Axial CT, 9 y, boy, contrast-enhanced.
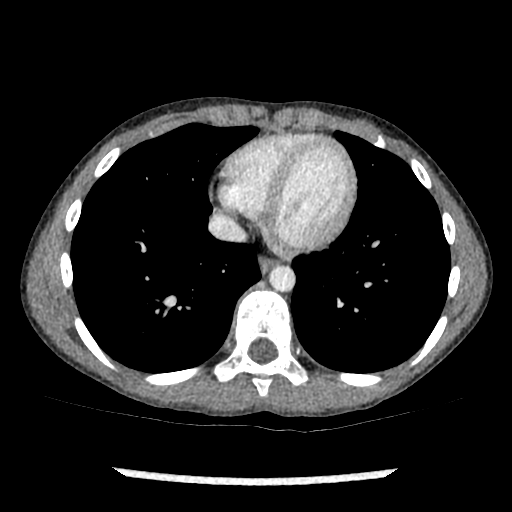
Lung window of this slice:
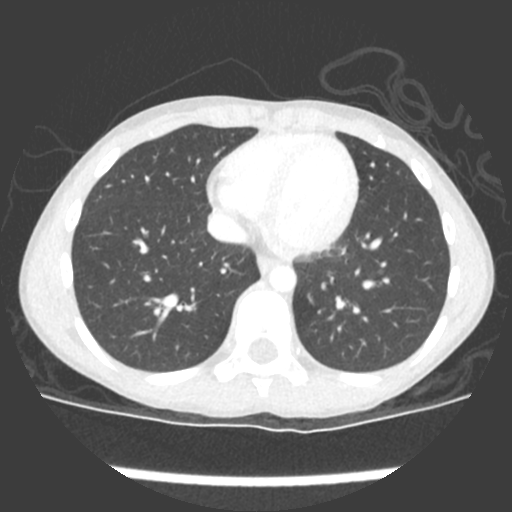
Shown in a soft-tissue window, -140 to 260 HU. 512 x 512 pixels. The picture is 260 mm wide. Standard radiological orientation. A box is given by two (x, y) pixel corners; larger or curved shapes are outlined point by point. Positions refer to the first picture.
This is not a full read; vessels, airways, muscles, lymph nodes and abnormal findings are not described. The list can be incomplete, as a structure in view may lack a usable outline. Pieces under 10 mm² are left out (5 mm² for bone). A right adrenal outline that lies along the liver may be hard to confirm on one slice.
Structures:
The right lung is at outline (187, 124) (216, 128) (252, 126) (257, 130) (211, 170) (206, 189) (211, 205) (207, 231) (220, 242) (251, 247) (260, 277) (235, 301) (227, 334) (212, 355) (184, 369) (144, 371) (129, 367) (108, 354) (86, 326) (74, 294) (72, 237) (88, 193) (125, 152) with a hole (135, 239) (140, 239) (148, 248) (144, 254) (133, 242) with a hole (170, 293) (177, 295) (179, 304) (194, 305) (190, 310) (173, 308) (160, 320) (163, 305) (153, 299) (162, 299). The heart is at outline (292, 132) (323, 134) (336, 140) (349, 156) (356, 176) (355, 196) (341, 231) (329, 243) (302, 252) (280, 251) (251, 241) (218, 213) (209, 195) (214, 170) (230, 154) (258, 138). Spinal canal at outline (257, 338) (267, 338) (275, 344) (277, 350) (272, 360) (266, 363) (258, 363) (250, 357) (248, 353) (248, 347). Esophagus: (259, 256)-(279, 274). Left lung at outline (338, 132) (356, 136) (396, 156) (409, 167) (435, 202) (449, 249) (447, 292) (433, 328) (406, 359) (376, 371) (343, 371) (317, 361) (300, 342) (292, 313) (292, 295) (296, 285) (294, 260) (330, 249) (348, 225) (358, 199) (356, 168) (345, 145) (336, 136) with a hole (337, 295) (346, 303) (339, 310) (335, 307). Bones: (59, 253)-(72, 287); (65, 199)-(80, 231); outline (77, 318) (79, 318) (83, 323) (101, 352) (113, 366) (112, 368) (99, 360) (84, 343) (75, 326) (75, 320); (94, 148)-(119, 176); outline (188, 369) (196, 369) (196, 371) (192, 376) (187, 379) (174, 384) (157, 385) (149, 382) (146, 379) (149, 376) (155, 374) (176, 372); outline (263, 290) (275, 292) (285, 302) (291, 333) (289, 351) (307, 377) (305, 381) (295, 385) (280, 373) (265, 374) (261, 378) (271, 381) (264, 396) (260, 395) (252, 380) (257, 376) (255, 373) (241, 371) (225, 381) (220, 381) (214, 372) (216, 366) (224, 362) (237, 345) (235, 331) (238, 308) (242, 300) (252, 292) with a hole (258, 336) (268, 337) (278, 350) (278, 356) (264, 365) (254, 362) (247, 355) (250, 342); outline (344, 373) (373, 375) (377, 376) (380, 379) (370, 386) (354, 386) (346, 383) (341, 379) (340, 376); (375, 136)-(384, 147); (412, 159)-(431, 188); outline (444, 316) (446, 318) (446, 325) (439, 339) (434, 346) (418, 362) (412, 364) (412, 362) (423, 349) (427, 339) (438, 321); (442, 213)-(455, 243); (448, 266)-(460, 296). Skin surface at outline (206, 97) (267, 102) (315, 101) (356, 108) (393, 124) (431, 157) (477, 222) (492, 266) (491, 290) (485, 308) (473, 328) (447, 356) (404, 390) (361, 411) (330, 417) (283, 417) (260, 413) (218, 418) (140, 403) (72, 367) (45, 344) (25, 313) (20, 281) (28, 245) (52, 197) (84, 155) (120, 124) (163, 104).